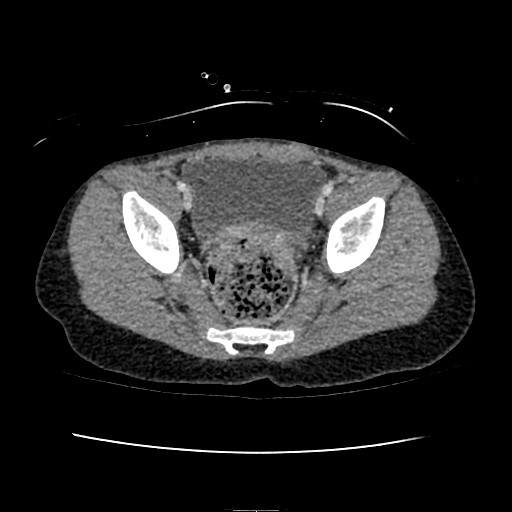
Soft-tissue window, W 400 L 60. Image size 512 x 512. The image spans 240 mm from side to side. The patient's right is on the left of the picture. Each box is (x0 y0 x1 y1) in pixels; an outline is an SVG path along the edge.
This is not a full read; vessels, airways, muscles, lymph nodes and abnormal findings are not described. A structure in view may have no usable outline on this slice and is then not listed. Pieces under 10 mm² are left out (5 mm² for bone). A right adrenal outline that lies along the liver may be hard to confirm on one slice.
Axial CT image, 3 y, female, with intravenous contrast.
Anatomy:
| Label | Position |
|---|---|
| Urinary bladder | outline M226 156L296 161L324 171L325 179L315 197L311 231L306 239L296 241L262 226H239L216 235H202L195 230L192 222L193 196L182 178L183 168L198 160Z; 20.8 cm² |
| Rectum | outline M248 234L282 240L293 249L297 259V284L293 299L282 315L267 323H240L228 318L214 302L208 284L206 263L210 253L226 240Z; 15.0 cm² |
| Uterus and cervix | (221 228 257 238) |
| Bones | outline M129 191H134L165 215L173 224L178 241L179 259L172 272H162L154 267L132 245L126 231L122 212L123 196Z; outline M242 327L262 328L272 331L284 332L291 330L293 332V339L276 346L270 353L265 352L268 345L264 342H234L231 346L237 352L231 354L226 350L223 344L212 341L207 337V333L210 328L223 331Z; outline M372 197H380L384 201L383 223L374 248L359 265L343 272L332 271L326 257L327 240L331 227L343 214L364 204Z |
| Skin surface | outline M252 137L298 141L391 167L414 181L432 198L461 248L471 274L475 298L469 327L447 355L421 369L360 383L292 388L266 382L234 386L148 382L101 369L73 349L38 299L36 274L56 221L74 192L98 170L118 160L197 142Z |